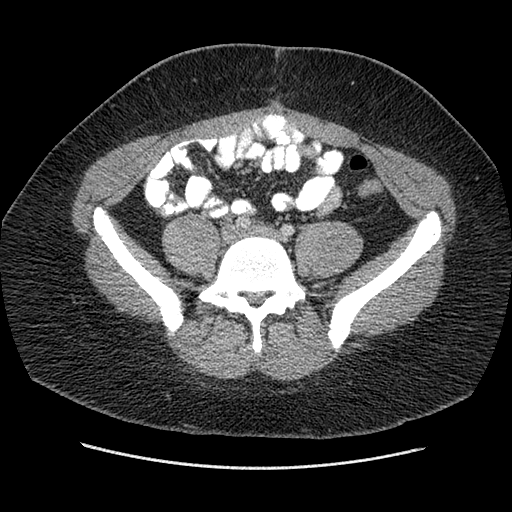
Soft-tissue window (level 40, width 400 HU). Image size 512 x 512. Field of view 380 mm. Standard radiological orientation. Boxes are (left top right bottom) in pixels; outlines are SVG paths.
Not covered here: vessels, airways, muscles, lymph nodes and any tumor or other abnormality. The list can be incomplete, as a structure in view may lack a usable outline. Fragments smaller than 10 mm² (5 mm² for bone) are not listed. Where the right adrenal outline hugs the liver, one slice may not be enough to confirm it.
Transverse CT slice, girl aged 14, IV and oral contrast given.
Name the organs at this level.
Small bowel and large bowel.
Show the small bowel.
Outline M271 114L282 117L314 142L342 152L341 164L335 175L340 198L331 211L321 217L298 211L278 212L267 199L274 193L293 194L303 180L299 173L261 176L250 172L231 177L213 159L207 164L205 176L212 183L221 184L233 204L255 205L253 213H229L214 219L204 210L189 209L165 220L152 208L144 195L145 186L156 162L168 149L190 139L233 134Z.
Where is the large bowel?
At (348 154 367 172); (358 178 382 196).
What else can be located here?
Bone: outline M97 208L104 211L118 237L123 240L122 243L126 249L140 265L162 281L177 296L179 313L183 319L173 331L164 323L160 313V306L120 265L97 232L93 219L94 211Z; outline M249 237H263L277 242L285 251L295 282L304 292L303 299L295 301L293 307L287 306L281 314L270 312L261 320L259 332L262 345L258 352L252 347L253 326L243 312L229 311L225 306L199 297L216 281L229 248Z with a hole M240 290H273L275 293L260 307L253 308L245 298L237 295Z; outline M430 212L436 213L440 222V236L437 241L396 280L380 290L359 309L349 325L348 334L338 347H334L328 332L331 329L330 324L335 305L343 297L359 289L389 267L405 250L418 225Z
Body surface (skin): outline M232 43L332 48L387 64L429 92L491 160L510 219V293L487 363L469 395L458 404L389 431L362 437H221L162 431L112 419L56 395L38 384L29 373L14 338L1 293V221L7 210L57 143L136 75L174 54Z